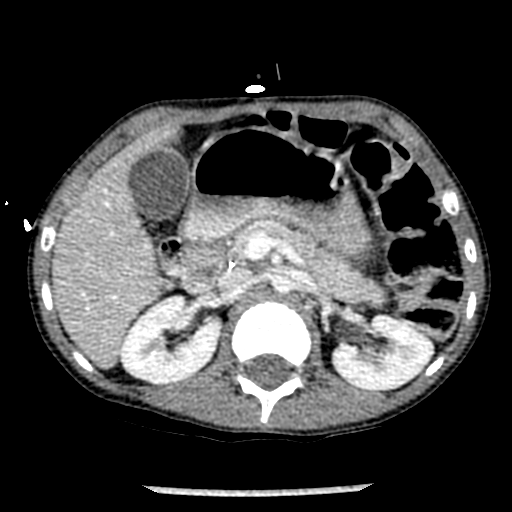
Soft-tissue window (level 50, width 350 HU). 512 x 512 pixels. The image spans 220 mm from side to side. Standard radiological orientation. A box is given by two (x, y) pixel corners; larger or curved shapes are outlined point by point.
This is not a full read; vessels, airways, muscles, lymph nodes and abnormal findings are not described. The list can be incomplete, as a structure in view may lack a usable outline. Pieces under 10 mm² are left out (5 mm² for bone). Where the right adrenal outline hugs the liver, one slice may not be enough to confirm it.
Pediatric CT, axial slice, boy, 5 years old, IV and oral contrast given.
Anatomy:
Liver: outline (164, 127) (174, 127) (175, 136) (138, 153) (131, 160) (126, 177) (130, 203) (153, 249) (158, 284) (129, 321) (115, 360) (103, 367) (75, 343) (60, 315) (53, 279) (58, 238) (90, 178) (123, 148). Right kidney: outline (171, 297) (183, 298) (185, 305) (179, 318) (163, 333) (167, 350) (172, 350) (188, 339) (209, 316) (216, 315) (220, 318) (220, 329) (215, 348) (202, 367) (190, 375) (160, 383) (130, 373) (124, 366) (121, 353) (124, 342) (137, 321) (150, 308). Gallbladder: outline (158, 150) (170, 151) (182, 158) (189, 172) (187, 192) (181, 206) (175, 214) (164, 220) (151, 219) (140, 211) (128, 181) (132, 166) (143, 156). Large intestine at outline (186, 202) (178, 228) (178, 238) (182, 241) (180, 247) (179, 275) (181, 285) (186, 292) (178, 288) (173, 288) (160, 294) (150, 303) (151, 298) (160, 285) (160, 264) (158, 250) (140, 215) (153, 223) (161, 224) (169, 222) (178, 214); outline (265, 109) (370, 124) (390, 134) (414, 156) (441, 200) (464, 273) (465, 288) (457, 322) (447, 342) (440, 343) (394, 314) (396, 294) (383, 282) (387, 270) (376, 221) (352, 167) (334, 153) (282, 131) (239, 124) (249, 113). Stomach at outline (231, 128) (272, 130) (341, 161) (353, 181) (365, 214) (371, 241) (369, 264) (360, 265) (300, 228) (267, 216) (253, 217) (225, 236) (197, 234) (182, 239) (180, 234) (191, 195) (194, 160) (213, 135). Duodenum: (182, 237)-(225, 293). Pancreas: outline (257, 221) (268, 221) (287, 228) (347, 263) (382, 288) (385, 294) (383, 304) (377, 305) (361, 300) (346, 301) (333, 297) (319, 283) (303, 256) (289, 241) (266, 231) (258, 230) (250, 233) (243, 246) (244, 259) (233, 259) (230, 256) (230, 248) (235, 237) (245, 227). Spinal canal: (249, 356)-(289, 388). Left kidney at outline (378, 314) (390, 316) (411, 327) (433, 344) (434, 351) (424, 367) (406, 382) (388, 389) (372, 390) (359, 387) (341, 376) (334, 367) (332, 354) (344, 343) (355, 344) (376, 355) (390, 352) (393, 344) (386, 338) (378, 339) (372, 328) (372, 321). Bones: (41, 227)-(55, 250); (42, 284)-(52, 309); (74, 352)-(92, 370); outline (265, 302) (285, 305) (293, 310) (305, 325) (310, 344) (306, 356) (299, 365) (277, 353) (265, 352) (243, 361) (235, 353) (232, 347) (232, 337) (238, 321) (251, 307); outline (238, 376) (241, 376) (251, 381) (258, 387) (266, 391) (272, 391) (295, 377) (299, 378) (301, 385) (296, 387) (291, 393) (283, 395) (279, 398) (273, 405) (267, 417) (267, 420) (263, 422) (261, 420) (262, 404) (260, 400) (255, 395) (251, 393) (246, 393) (242, 389) (241, 384) (237, 379); (426, 357)-(443, 375); (442, 192)-(460, 214); (464, 239)-(476, 261); (466, 292)-(475, 318). The skin surface is at outline (250, 92) (281, 97) (361, 95) (394, 106) (415, 122) (437, 148) (463, 186) (479, 221) (490, 269) (489, 301) (481, 329) (465, 357) (437, 389) (412, 408) (378, 426) (332, 436) (224, 433) (125, 407) (104, 400) (80, 385) (51, 353) (36, 325) (27, 284) (30, 233) (46, 196) (72, 162) (113, 122) (144, 104) (174, 98) (232, 96).